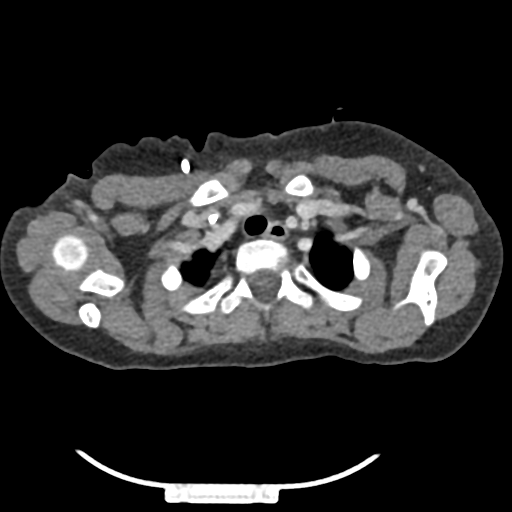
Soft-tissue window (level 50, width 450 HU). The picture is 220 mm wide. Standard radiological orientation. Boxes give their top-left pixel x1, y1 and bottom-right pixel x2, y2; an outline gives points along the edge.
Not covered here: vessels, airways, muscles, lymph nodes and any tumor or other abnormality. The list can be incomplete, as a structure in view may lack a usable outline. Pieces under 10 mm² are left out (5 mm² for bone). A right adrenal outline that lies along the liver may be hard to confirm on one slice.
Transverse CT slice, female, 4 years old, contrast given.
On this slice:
| Structure | Location |
|---|---|
| Right lung | x1=182 y1=249 x2=215 y2=284 |
| Vertebral canal | x1=248 y1=270 x2=280 y2=302 |
| Esophagus | x1=263 y1=221 x2=288 y2=242 |
| Left lung | x1=310 y1=234 x2=351 y2=288 |
| Bone | x1=53 y1=236 x2=86 y2=269; x1=79 y1=303 x2=100 y2=327; x1=80 y1=270 x2=123 y2=296; x1=162 y1=265 x2=181 y2=290; outline [227, 279, 230, 280, 230, 286, 220, 296, 212, 311, 204, 313, 191, 313, 184, 309, 184, 307, 192, 300, 198, 298]; x1=191 y1=180 x2=227 y2=205; x1=221 y1=279 x2=251 y2=313; x1=236 y1=240 x2=285 y2=272; outline [285, 270, 289, 273, 294, 285, 311, 298, 311, 304, 308, 307, 293, 302, 285, 295, 279, 298, 278, 297, 278, 292, 282, 284, 281, 274]; x1=286 y1=175 x2=312 y2=196; outline [300, 265, 303, 266, 309, 274, 324, 288, 332, 292, 359, 298, 361, 300, 359, 305, 351, 310, 339, 310, 329, 305, 319, 292, 306, 283, 297, 279, 295, 271, 296, 268]; x1=353 y1=249 x2=369 y2=279; outline [427, 251, 439, 252, 446, 259, 444, 268, 436, 276, 433, 282, 436, 291, 436, 304, 433, 320, 429, 324, 425, 323, 424, 315, 420, 307, 415, 302, 407, 302, 396, 306, 407, 297, 414, 272, 422, 254] |
| Body surface (skin) | outline [334, 120, 357, 120, 383, 126, 438, 156, 467, 181, 497, 229, 503, 250, 497, 287, 473, 334, 450, 355, 434, 361, 391, 365, 321, 357, 265, 367, 116, 369, 73, 355, 51, 343, 1, 291, 1, 226, 21, 208, 49, 194, 70, 175, 87, 178, 96, 159, 109, 148, 118, 144, 133, 145, 144, 138, 155, 137, 183, 138, 199, 150, 210, 136, 216, 134, 264, 134] |